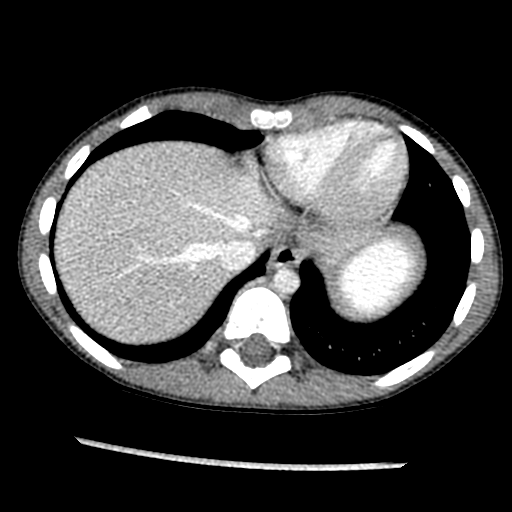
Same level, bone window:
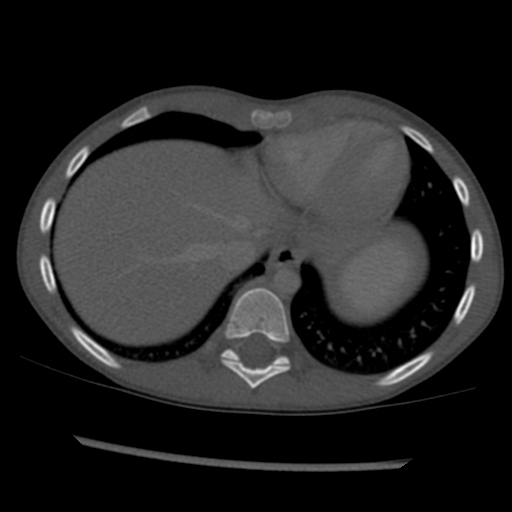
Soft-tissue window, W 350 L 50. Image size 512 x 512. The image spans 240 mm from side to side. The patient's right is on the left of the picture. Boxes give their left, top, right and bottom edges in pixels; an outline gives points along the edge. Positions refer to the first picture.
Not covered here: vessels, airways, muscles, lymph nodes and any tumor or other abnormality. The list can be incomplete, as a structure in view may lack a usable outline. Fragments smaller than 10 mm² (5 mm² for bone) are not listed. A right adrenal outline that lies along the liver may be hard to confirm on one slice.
Axial CT image, 5-year-old boy.
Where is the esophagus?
At left=269, top=244, right=306, bottom=269.
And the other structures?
Liver: outline (156, 142) (202, 145) (237, 157) (284, 209) (319, 229) (347, 229) (380, 220) (386, 220) (388, 227) (348, 252) (329, 272) (298, 242) (274, 241) (230, 277) (183, 332) (144, 342) (111, 337) (81, 315) (64, 287) (55, 257) (57, 226) (71, 190) (91, 166) (121, 150)
Right lung: outline (264, 252) (268, 253) (265, 271) (237, 292) (225, 320) (204, 345) (190, 355) (165, 363) (139, 363) (111, 353) (72, 319) (60, 297) (59, 283) (84, 320) (110, 338) (126, 343) (165, 340) (187, 329) (204, 312) (223, 286); outline (166, 109) (192, 110) (255, 129) (260, 132) (262, 139) (256, 146) (234, 154) (183, 141) (145, 143) (123, 149) (97, 161) (72, 181) (92, 150) (104, 139)
Spinal canal: left=242, top=335, right=271, bottom=364
Heart: outline (346, 117) (367, 117) (395, 129) (405, 145) (407, 170) (396, 203) (383, 216) (370, 222) (329, 228) (305, 220) (271, 193) (258, 174) (254, 160) (263, 146) (274, 138) (313, 130)
Left lung: outline (407, 138) (436, 161) (450, 180) (461, 204) (469, 232) (465, 286) (448, 325) (422, 352) (380, 373) (340, 371) (314, 358) (292, 326) (290, 304) (301, 284) (300, 267) (303, 262) (310, 262) (317, 269) (330, 308) (342, 320) (353, 324) (377, 322) (415, 293) (428, 268) (426, 247) (417, 230) (395, 215) (410, 175)
Stomach: outline (399, 228) (410, 231) (421, 249) (422, 269) (418, 279) (399, 301) (385, 311) (367, 317) (348, 313) (338, 304) (332, 292) (332, 281) (338, 268) (349, 255) (368, 241)
Skeleton: left=39, top=197, right=55, bottom=233; left=39, top=254, right=55, bottom=293; left=65, top=146, right=89, bottom=178; outline (71, 326) (74, 326) (79, 329) (103, 348) (120, 365) (120, 367) (110, 367) (94, 357) (74, 337) (70, 330); left=120, top=106, right=150, bottom=127; outline (227, 349) (233, 350) (238, 355) (240, 361) (246, 367) (252, 369) (257, 367) (263, 368) (270, 364) (278, 356) (287, 357) (289, 360) (290, 368) (284, 372) (272, 376) (254, 388) (251, 388) (235, 372) (222, 363) (220, 355); outline (256, 287) (268, 289) (281, 301) (289, 330) (287, 341) (273, 342) (260, 332) (254, 332) (247, 337) (241, 338) (226, 337) (224, 332) (236, 300) (246, 290); left=250, top=110, right=291, bottom=129; outline (429, 351) (433, 352) (429, 361) (420, 369) (405, 379) (388, 386) (379, 386) (376, 384) (376, 382) (379, 379) (384, 377) (396, 368); left=401, top=126, right=434, bottom=152; left=453, top=176, right=470, bottom=206; left=454, top=284, right=475, bottom=324; left=471, top=228, right=484, bottom=262
Outer skin contour: outline (186, 86) (220, 88) (264, 99) (284, 99) (334, 90) (360, 92) (392, 102) (434, 129) (471, 171) (497, 228) (503, 268) (502, 287) (495, 311) (484, 328) (446, 364) (397, 395) (352, 409) (305, 415) (200, 409) (168, 403) (113, 381) (78, 357) (46, 324) (22, 285) (18, 270) (18, 238) (26, 208) (48, 168) (84, 130) (138, 97)